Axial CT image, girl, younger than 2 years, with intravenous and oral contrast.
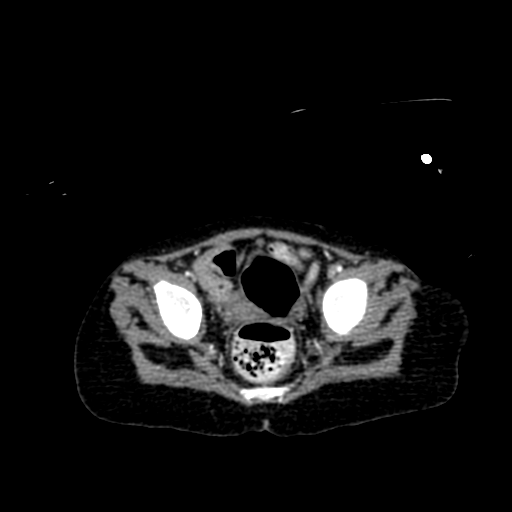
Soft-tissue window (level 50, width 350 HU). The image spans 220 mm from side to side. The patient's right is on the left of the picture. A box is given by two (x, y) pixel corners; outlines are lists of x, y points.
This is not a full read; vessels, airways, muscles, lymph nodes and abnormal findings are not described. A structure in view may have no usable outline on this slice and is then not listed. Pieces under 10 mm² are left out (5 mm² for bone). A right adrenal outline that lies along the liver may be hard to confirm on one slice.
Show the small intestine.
Outline (258, 236) (271, 240) (310, 246) (316, 250) (319, 255) (321, 267) (314, 285) (307, 293) (305, 293) (303, 290) (302, 281) (297, 268) (289, 261) (256, 245) (254, 241).
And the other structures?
- Large intestine: outline (222, 245) (232, 245) (241, 254) (260, 249) (294, 268) (300, 282) (302, 299) (286, 319) (264, 315) (241, 301) (215, 305) (207, 300) (192, 262) (205, 251)
- Uterus and cervix: outline (229, 304) (241, 304) (253, 311) (257, 315) (257, 317) (245, 319) (232, 324) (225, 323) (220, 317) (219, 309) (222, 306)
- Rectum: outline (251, 320) (279, 322) (294, 329) (295, 360) (288, 374) (274, 383) (264, 385) (250, 383) (239, 378) (230, 367) (228, 357) (232, 336) (242, 323)
- Skeleton: outline (162, 280) (184, 288) (199, 302) (201, 318) (198, 330) (194, 336) (188, 339) (179, 337) (172, 333) (164, 323) (154, 290) (154, 286); (242, 388)-(285, 399); outline (351, 278) (361, 280) (365, 284) (365, 308) (361, 319) (346, 333) (340, 334) (333, 330) (326, 321) (323, 312) (323, 299) (331, 286) (339, 281)
- Outer skin contour: outline (239, 215) (290, 218) (334, 228) (387, 249) (419, 275) (450, 293) (462, 306) (467, 319) (467, 337) (457, 382) (450, 396) (428, 409) (301, 436) (265, 433) (201, 435) (113, 423) (90, 411) (76, 386) (74, 347) (82, 318) (106, 277) (122, 260) (143, 246) (208, 222)